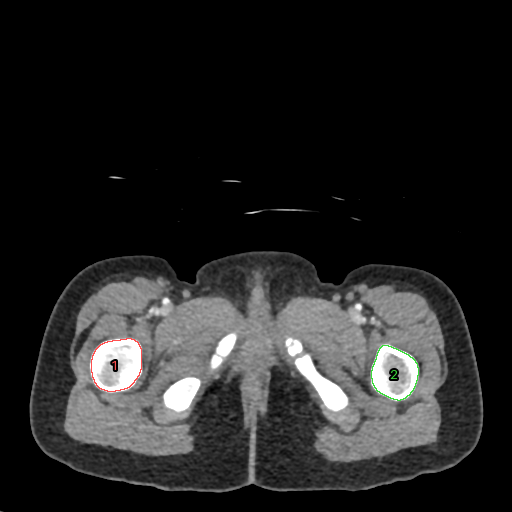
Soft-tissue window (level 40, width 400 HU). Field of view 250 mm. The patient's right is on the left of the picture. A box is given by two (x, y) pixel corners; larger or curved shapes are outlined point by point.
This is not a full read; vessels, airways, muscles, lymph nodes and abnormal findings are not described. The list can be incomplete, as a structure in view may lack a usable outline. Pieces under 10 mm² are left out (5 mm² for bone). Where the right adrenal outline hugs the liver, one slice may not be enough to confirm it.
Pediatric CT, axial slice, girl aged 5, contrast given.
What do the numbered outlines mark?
1: right proximal femur
2: left proximal femur
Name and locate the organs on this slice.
The right proximal femur is at (91, 338)-(141, 391). Left proximal femur at (371, 345)-(418, 400). The other bones are at (164, 377)-(199, 411); (211, 334)-(235, 367); (286, 338)-(302, 355); outline (305, 355) (309, 356) (313, 367) (323, 378) (335, 384) (343, 392) (347, 398) (347, 403) (344, 407) (335, 411) (326, 406) (314, 385) (299, 370) (295, 363) (296, 359). The outer skin contour is at outline (248, 251) (295, 254) (329, 279) (340, 278) (362, 266) (388, 264) (417, 268) (442, 281) (463, 312) (479, 373) (483, 416) (479, 437) (471, 451) (442, 471) (371, 489) (279, 492) (245, 488) (226, 493) (166, 491) (102, 479) (76, 471) (43, 451) (30, 424) (32, 381) (50, 314) (65, 287) (78, 273) (101, 260) (146, 255) (165, 261) (183, 275) (190, 275) (213, 260).